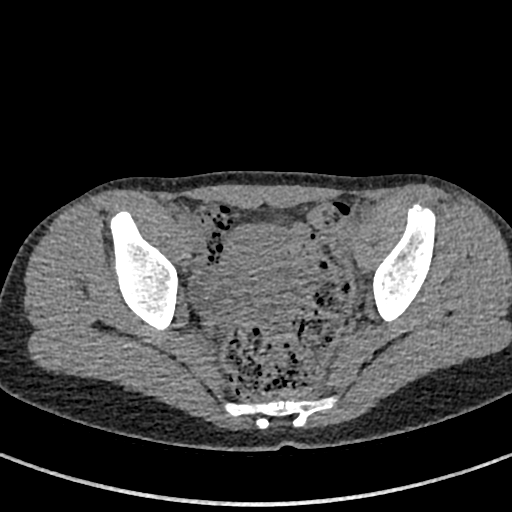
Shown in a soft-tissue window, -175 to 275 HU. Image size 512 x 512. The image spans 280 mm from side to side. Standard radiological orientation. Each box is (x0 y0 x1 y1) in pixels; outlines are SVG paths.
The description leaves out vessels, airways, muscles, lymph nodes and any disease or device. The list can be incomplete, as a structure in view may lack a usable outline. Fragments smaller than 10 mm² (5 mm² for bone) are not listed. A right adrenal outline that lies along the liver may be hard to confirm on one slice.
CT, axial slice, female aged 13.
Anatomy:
| Organ or tissue | Where |
|---|---|
| Gonad | outline M201 269L220 270L230 278L233 284L234 303L228 314L222 319L209 320L204 318L195 310L190 301L188 294L189 278L192 273Z |
| Large bowel | outline M200 202L225 204L235 208L239 212L237 220L226 234V249L223 258L220 263L213 268L207 267L204 263L203 233L192 216L193 208Z; outline M334 199L347 201L353 213L329 243L328 252L355 277L357 293L353 315L343 328L333 360L328 367L320 369L303 356L288 330L291 315L313 300L317 284L303 258L304 235L295 226L312 207Z |
| Rectum | outline M248 321L270 323L285 332L302 359L325 374V383L319 394L309 398L251 403L242 402L231 394L222 366L221 345L230 331Z |
| Uterus with cervix | outline M250 223L289 228L302 237L300 259L313 278V290L310 299L289 312L283 325L268 319L247 318L224 329L222 323L236 307L237 289L233 277L221 266L226 259L232 231Z |
| Bladder | outline M277 211L290 212L295 214L297 217L293 221L285 223L266 221L261 217L264 214Z |
| Bone | outline M121 211H126L131 216L141 237L162 254L176 271L174 312L169 324L163 329L150 325L135 313L125 301L119 287L110 226L112 218Z; outline M329 398H332L334 400L331 407L319 409L312 412L306 417L305 422L299 426H295L293 423V421L300 414L298 411L274 415L262 411H255L252 413L248 412L238 415H232L226 409L227 404H247L254 406L257 404H268L271 402L280 401L319 402Z; (256 418 268 428); outline M415 204L422 209L430 210L435 219L429 268L408 306L396 318L388 321L378 311L373 292V279L380 264L401 239L407 225L408 210Z |
| Body surface (skin) | outline M224 171L310 172L340 176L423 174L463 188L509 221L510 396L434 425L361 443L318 449L212 451L165 445L102 431L47 413L1 392V280L22 243L40 222L71 200L113 180Z |